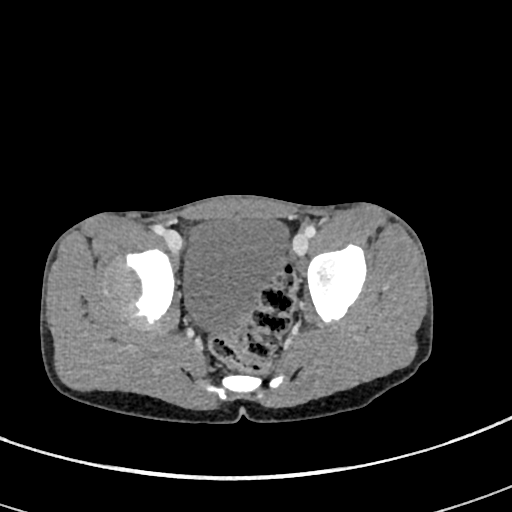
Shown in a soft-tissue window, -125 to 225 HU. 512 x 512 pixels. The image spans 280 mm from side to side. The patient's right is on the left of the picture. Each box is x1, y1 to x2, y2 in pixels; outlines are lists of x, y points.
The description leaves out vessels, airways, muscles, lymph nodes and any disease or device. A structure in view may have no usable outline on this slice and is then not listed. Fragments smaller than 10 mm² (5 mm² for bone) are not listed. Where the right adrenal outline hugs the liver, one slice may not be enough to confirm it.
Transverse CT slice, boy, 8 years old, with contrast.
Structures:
| Organ or tissue | Where |
|---|---|
| Small intestine | x1=178 y1=219 x2=195 y2=237 |
| Urinary bladder | outline [262, 218, 281, 220, 289, 230, 288, 248, 281, 267, 258, 287, 238, 324, 210, 331, 202, 329, 190, 316, 183, 293, 184, 256, 189, 232, 200, 222, 212, 219] |
| Large intestine | outline [289, 259, 297, 269, 299, 292, 293, 322, 278, 349, 270, 373, 259, 376, 227, 368, 210, 352, 209, 337, 215, 332, 238, 327, 246, 318, 260, 288] |
| Skeleton | x1=127 y1=250 x2=173 y2=322; x1=217 y1=389 x2=224 y2=397; x1=223 y1=376 x2=259 y2=391; x1=271 y1=378 x2=280 y2=386; outline [350, 245, 357, 246, 363, 253, 365, 277, 357, 296, 345, 313, 338, 319, 326, 321, 318, 313, 312, 300, 308, 286, 308, 267, 312, 260, 320, 254, 338, 251] |
| Outer skin contour | outline [228, 194, 267, 196, 304, 205, 367, 202, 396, 214, 406, 222, 423, 248, 433, 296, 433, 338, 429, 353, 419, 368, 408, 379, 364, 407, 292, 423, 165, 423, 112, 413, 63, 395, 48, 378, 40, 349, 42, 281, 46, 261, 55, 242, 75, 224, 102, 212, 162, 211] |